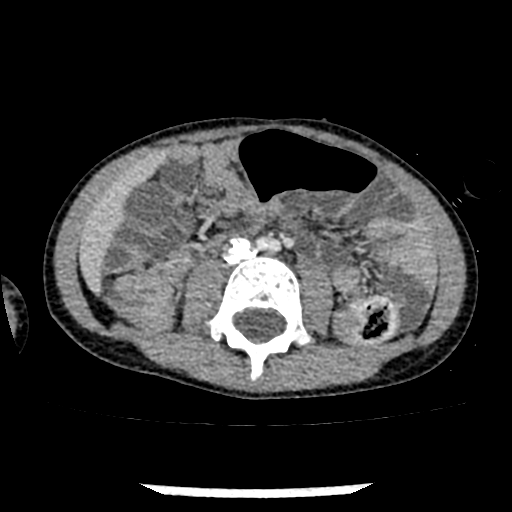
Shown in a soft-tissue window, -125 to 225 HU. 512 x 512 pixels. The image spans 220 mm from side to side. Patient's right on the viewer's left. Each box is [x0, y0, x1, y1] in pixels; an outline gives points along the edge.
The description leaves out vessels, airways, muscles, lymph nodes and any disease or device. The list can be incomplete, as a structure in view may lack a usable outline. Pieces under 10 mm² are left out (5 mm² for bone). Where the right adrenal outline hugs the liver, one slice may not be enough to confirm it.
Axial CT, male aged 6, contrast-enhanced.
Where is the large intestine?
Outline 158,262 164,263 170,269 169,279 174,290 173,323 168,330 149,331 130,323 107,306 102,296 102,283 105,279 112,280 135,268 145,269; outline 265,127 286,128 357,152 376,165 378,174 360,194 301,189 283,193 272,202 263,220 251,220 246,215 249,188 237,157 236,145 246,134; outline 370,295 384,296 393,302 397,310 395,332 389,338 377,343 351,345 341,341 332,331 334,314 353,300.
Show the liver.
Outline 163,149 166,149 167,153 156,169 149,176 131,183 121,194 122,216 103,249 100,262 99,293 96,295 84,278 79,258 80,239 88,215 106,188 125,169 142,158.
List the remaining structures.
Small intestine: outline 235,137 237,161 230,161 227,165 245,186 243,208 235,215 225,216 214,207 199,203 199,196 217,201 225,196 223,190 209,187 199,172 184,203 195,220 195,228 178,249 163,259 103,274 105,249 124,220 147,229 160,228 170,221 175,201 160,179 160,170 169,153 181,146 198,148 205,143 218,143; outline 383,174 400,183 416,201 430,229 436,251 437,275 431,302 422,319 403,331 399,330 398,307 382,286 385,267 376,254 378,241 365,231 361,223 343,217 322,217 313,211 295,218 318,237 339,244 350,253 360,280 359,295 351,298 337,288 319,262 296,252 294,235 282,214 284,201 291,193 344,195 358,199
Gallbladder: outline 139,182 159,185 171,196 173,203 172,212 167,221 162,225 155,227 139,225 131,221 125,215 122,209 123,194 131,185
Skeleton: outline 256,258 277,260 293,274 298,284 301,324 309,340 300,343 293,339 284,352 270,352 263,360 260,374 253,379 249,354 243,348 231,347 222,331 219,339 214,339 209,322 219,311 234,270 243,261 with a hole 247,306 275,308 288,322 286,330 266,343 254,344 248,341 231,323 231,316
Outer skin contour: [1, 292, 24, 318]; outline 211,118 245,118 251,121 294,118 336,124 372,140 410,164 454,206 473,247 477,264 477,296 461,340 438,365 408,381 367,391 301,399 244,399 114,365 64,330 44,303 42,268 50,229 70,191 93,166 115,150 159,130